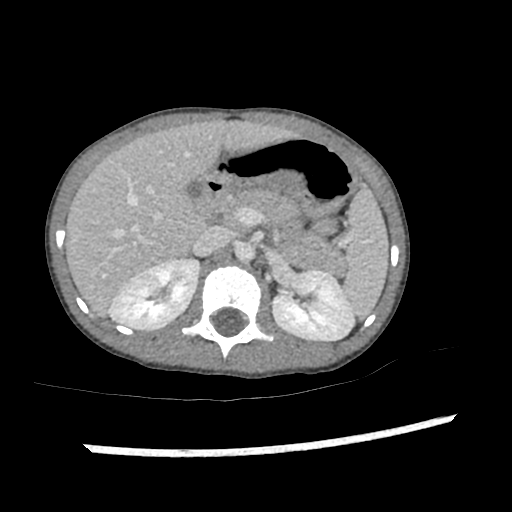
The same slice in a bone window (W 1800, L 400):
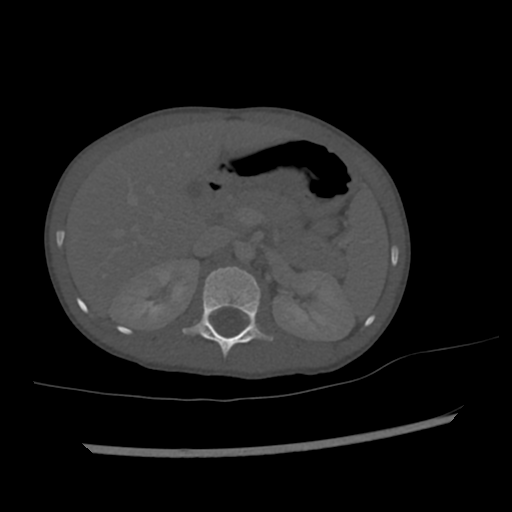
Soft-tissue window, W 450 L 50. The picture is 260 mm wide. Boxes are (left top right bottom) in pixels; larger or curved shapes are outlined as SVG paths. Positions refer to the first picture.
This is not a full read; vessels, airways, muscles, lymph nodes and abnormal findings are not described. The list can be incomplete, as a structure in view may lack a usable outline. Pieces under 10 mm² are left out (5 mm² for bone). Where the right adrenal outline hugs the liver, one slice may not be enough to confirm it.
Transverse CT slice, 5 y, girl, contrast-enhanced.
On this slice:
Spinal canal: (210 307 249 336)
Liver: outline M222 119L260 122L296 134L241 150L219 152L212 163L184 187L186 195L205 220L191 249L183 256L171 257L133 272L114 292L107 316L98 315L79 292L66 258V225L77 190L106 156L131 140L171 126Z
Gallbladder: (186 180 203 197)
Spleen: outline M361 188L369 189L377 203L389 246L385 281L373 308L363 320L357 316L343 288L349 269L347 250L354 236L350 226L349 210Z
Stomach: outline M295 136H308L323 142L340 153L355 171V191L337 211L329 215L311 218L304 213L300 182L291 175L279 174L253 185H240L211 167L222 152H239Z
Pancreas: outline M251 188H264L289 196L298 203L299 211L294 216L283 221L270 222L252 207H239L233 213L234 218L250 230L245 233L237 231L223 221V211L227 203L235 194Z; (279 232 347 277)
Duodenum: outline M209 169L229 180L234 185L216 213L207 219L199 212L194 202L201 195L204 189V183L198 178Z
Small intestine: (277 213 338 241)
Large intestine: (263 176 299 195)
Right kidney: outline M194 258L199 261L195 291L186 309L176 319L158 329L141 330L111 318L109 308L112 300L131 276L168 260Z
Left kidney: outline M311 270H321L329 274L337 282L351 307L354 315L353 325L348 333L339 339L312 340L297 337L282 329L274 319L272 300L274 296L287 289L289 276L294 272Z
Bones: (56 230 64 246); (76 298 88 313); (116 325 132 334); outline M225 267L244 270L255 280L260 289L255 323L262 333L273 338L271 340L253 338L247 342L236 343L224 356L217 342L198 333H184L182 329L195 325L201 319L205 280L212 271Z with a hole M230 305L244 312L250 322L237 335L224 337L214 329L208 316L218 308Z; (364 315 375 326); (391 246 398 265)
Skin surface: outline M184 107L281 108L300 112L327 123L354 140L387 172L401 201L407 224V277L391 319L373 343L351 361L323 373L264 378L155 369L100 347L68 316L54 288L45 247L48 210L61 177L71 162L102 136L147 114Z